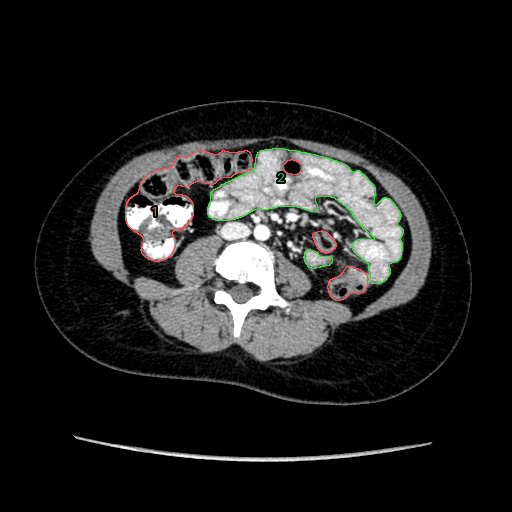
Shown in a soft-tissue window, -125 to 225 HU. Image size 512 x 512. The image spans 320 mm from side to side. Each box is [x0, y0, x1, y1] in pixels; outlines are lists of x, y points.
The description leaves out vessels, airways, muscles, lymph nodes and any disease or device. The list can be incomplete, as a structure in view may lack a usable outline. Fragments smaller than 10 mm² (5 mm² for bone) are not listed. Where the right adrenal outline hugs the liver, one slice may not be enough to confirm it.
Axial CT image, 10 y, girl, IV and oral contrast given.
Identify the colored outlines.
1: large intestine
2: small intestine
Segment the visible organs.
The large intestine is at outline 197,150 213,154 222,150 247,150 252,158 251,168 231,177 222,177 213,184 196,181 187,186 178,185 174,192 187,196 193,203 192,218 186,226 172,232 175,246 170,256 159,261 148,259 140,250 142,237 126,223 126,202 138,191 140,182 149,173 167,168 178,156 188,156; [283, 159, 301, 174]; outline 321,230 327,232 336,243 335,248 326,253 320,251 317,248 312,237 312,234 314,232; outline 346,266 358,268 363,271 368,278 367,285 363,292 352,292 343,299 335,300 330,296 328,292 328,281 338,276. Small intestine at outline 272,148 323,156 347,165 353,172 359,170 375,187 375,204 384,197 395,204 401,214 397,224 403,229 400,238 402,251 400,258 389,264 390,273 385,280 371,283 368,264 353,251 351,244 357,239 374,238 333,197 317,196 317,211 278,206 258,208 229,220 215,220 208,216 210,192 250,172 257,152; outline 307,249 317,252 320,256 331,256 332,262 329,265 320,267 308,267 303,257 304,252. Skeleton at outline 243,241 257,244 270,253 274,289 286,305 270,304 265,309 250,309 244,318 239,335 235,336 230,309 224,303 216,303 215,293 223,291 229,294 236,303 243,304 259,295 261,287 253,281 246,280 242,283 237,279 224,277 216,270 216,261 229,245. Outer skin contour at outline 229,100 294,102 357,118 402,144 441,188 459,222 469,255 469,312 463,332 447,358 406,393 378,403 318,406 277,399 235,385 127,373 84,355 51,321 36,286 34,254 46,214 64,187 101,150 143,122 177,109.